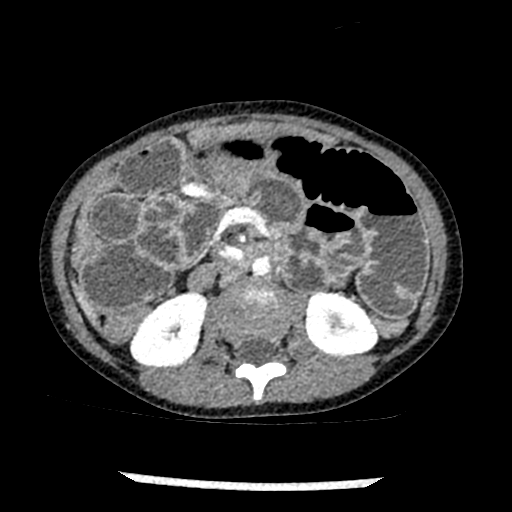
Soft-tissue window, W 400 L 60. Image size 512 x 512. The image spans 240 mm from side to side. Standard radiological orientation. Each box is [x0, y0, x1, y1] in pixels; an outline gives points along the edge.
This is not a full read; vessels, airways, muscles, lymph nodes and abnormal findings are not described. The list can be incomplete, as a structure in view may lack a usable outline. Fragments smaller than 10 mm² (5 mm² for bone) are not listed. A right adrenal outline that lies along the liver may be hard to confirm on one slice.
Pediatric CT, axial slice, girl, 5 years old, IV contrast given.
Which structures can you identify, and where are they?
Liver: outline 69,273 71,273 77,282 84,298 97,317 100,328 98,330 89,322 80,308 72,289. Large intestine at outline 110,169 112,169 115,173 115,181 117,185 101,192 92,202 87,211 87,219 94,233 98,237 99,242 87,251 79,266 76,269 73,269 70,264 71,251 80,208 93,184; outline 141,305 150,306 151,309 141,320 132,335 126,341 121,343 112,343 103,337 101,332 101,324 97,314 98,311 106,313 117,313; outline 250,121 271,121 302,126 332,136 338,139 338,142 331,144 302,133 279,133 266,141 261,141 255,137 246,135 229,135 200,145 192,145 187,139 187,133 195,128; outline 369,314 374,314 385,320 407,318 408,322 403,331 399,335 387,338 382,336 371,320. The small intestine is at outline 281,135 302,135 329,145 367,151 391,167 403,180 421,212 429,247 427,279 417,305 409,314 389,317 374,311 356,288 354,271 342,288 312,293 291,289 282,275 287,247 274,237 255,210 242,205 225,211 200,252 176,270 174,282 162,293 117,311 97,309 89,302 80,285 79,273 88,253 102,242 90,221 90,211 100,196 121,189 117,169 125,157 167,136 178,138 189,148 196,149 234,136 265,144. The right kidney is at outline 184,293 196,293 206,299 195,349 178,365 156,366 139,363 131,352 131,341 137,329 155,308. The duodenum is at outline 259,241 276,242 282,245 286,249 287,253 279,259 267,255 260,255 244,268 236,266 226,267 218,273 213,285 208,289 192,290 188,287 188,277 190,273 198,266 215,261 241,260 245,248. The left kidney is at outline 318,293 337,294 357,305 366,314 376,331 374,345 365,351 354,354 335,354 316,346 307,334 306,314 310,298. The bones are at outline 270,362 277,362 282,364 285,367 286,371 284,374 280,376 275,376 271,378 264,386 260,399 254,399 254,388 252,383 245,377 237,377 235,371 243,363 251,364 258,368; [256, 292, 272, 299]. Skin surface: outline 246,100 289,100 318,106 369,128 415,156 436,179 453,211 461,243 462,285 455,312 435,343 406,370 370,394 342,407 311,415 202,421 165,411 135,397 92,369 67,346 54,327 44,302 39,271 40,241 46,216 58,191 76,168 93,154 167,114 199,105.